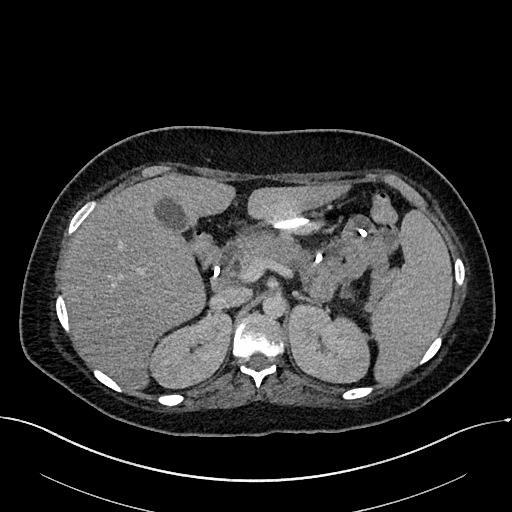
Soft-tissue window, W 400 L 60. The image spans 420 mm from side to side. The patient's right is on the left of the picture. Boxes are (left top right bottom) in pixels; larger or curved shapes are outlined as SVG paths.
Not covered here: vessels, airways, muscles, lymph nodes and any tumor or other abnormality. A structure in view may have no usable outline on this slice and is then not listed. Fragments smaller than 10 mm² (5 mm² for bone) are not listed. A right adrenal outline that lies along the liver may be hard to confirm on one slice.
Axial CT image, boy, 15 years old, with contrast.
On this slice:
Vertebral canal: outline M254 354L264 355L267 359V366L261 370L252 369L249 366V361L251 356Z
Liver: outline M172 174L223 182L233 186L235 194L224 210L199 215L193 227L190 212L176 196L163 193L152 201L151 212L155 222L164 230L180 234L185 241L201 278L205 303L197 315L166 329L157 337L147 363L149 380L142 388L131 389L95 368L74 343L64 298L66 254L78 229L100 205L135 184Z; outline M330 185H345L351 188L321 205L286 218H256L250 215L248 211L250 196L257 188Z; area 159.0 cm²
Gallbladder: outline M161 196L173 197L186 209L190 219V227L187 231L171 230L162 226L158 222L153 212V206L156 199Z; area 6.9 cm²
Spleen: outline M411 210L424 214L445 244L452 271L451 296L441 327L420 360L388 388L380 384L373 373L379 348L372 331V315L407 267L401 245V227Z; area 58.6 cm²
Stomach: outline M312 211L323 213L327 220L325 225L318 231L309 235L295 234L293 236L294 239L283 237L273 233L276 231V227L270 220H286Z; area 6.9 cm²
Pancreas: outline M262 234H271L297 242L301 246L298 254L297 268L294 269L289 267L276 259H260L251 261L247 268L242 271V264L239 258V252L241 248L249 241Z; outline M344 284L351 285L357 291V294L353 298L343 299L340 297V290Z; area 11.8 cm²
Duodenum: outline M262 221L270 222L275 230L260 233L250 238L240 247L237 252L240 265V275L238 281L229 287L214 292L212 290L210 278L214 274L213 267L216 259L225 244L231 237L245 227Z; area 11.1 cm²
Small bowel: outline M354 213L363 214L380 226H395L399 231V244L388 257L389 266L372 279L370 267L351 282L340 283L331 301L316 300L302 286L299 255L305 249L319 250L331 237L339 236L349 215Z; area 34.5 cm²
Large bowel: outline M197 231H203L208 233L212 238V242L219 248V251L212 263L211 268L205 272L201 270L200 263L193 255L187 242V240Z; outline M394 267L400 268L399 273L381 296L373 309L369 312L366 311L364 309V306L370 293L372 283L376 276Z; outline M377 190H382L388 195L398 216V222L396 224L390 223L382 225L375 222L371 218L370 196L372 192Z; area 15.3 cm²
Right adrenal: (207 309 222 311)
Left adrenal: (294 296 323 307)
Right kidney: outline M210 312L227 314L231 320L229 345L219 367L204 380L188 387L174 389L159 384L150 371V359L155 347L170 333L198 323Z; area 29.1 cm²
Left kidney: outline M298 305L320 308L332 321L336 316H345L358 326L370 355L369 368L360 379L353 382H330L313 377L300 369L294 359L288 334L290 314Z; area 33.1 cm²
Bone: outline M59 298L63 300L67 314L66 328L60 322L56 310V303Z; outline M90 202L93 203L92 209L77 227L71 232L69 228L72 219L78 211Z; outline M96 371H99L110 378L119 387V390L113 389L100 381L94 373Z; outline M170 395H178L182 399L174 405H166L160 401L161 397Z; outline M241 324L244 325L243 332L245 334L249 333L256 337L262 336L271 344L276 346L281 345V350L274 355H267L259 350L253 351L246 357L236 355L234 353V336L237 328Z; outline M242 366L256 372H259L271 366H274L275 370L272 373L266 374L257 385L254 378L250 374L242 371Z; outline M355 388H369L370 391L366 395L351 399H348L344 396L346 392Z; outline M436 339L440 340L438 349L430 358L425 361H422L425 353Z; outline M458 260L461 262L463 266V280L460 283L456 280L455 269L456 262Z
Body surface (skin): outline M167 126H219L259 131L340 128L382 136L418 154L457 191L469 209L487 251L495 292V321L483 352L459 379L418 409L376 425L335 433H268L252 437L167 435L113 419L71 393L26 356L20 341L18 320L22 287L36 239L54 201L85 164L129 136Z